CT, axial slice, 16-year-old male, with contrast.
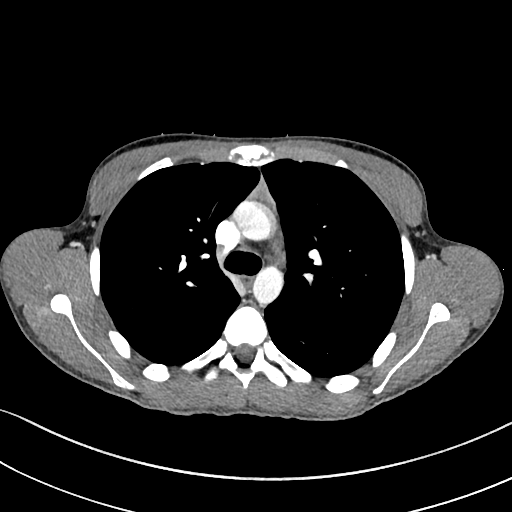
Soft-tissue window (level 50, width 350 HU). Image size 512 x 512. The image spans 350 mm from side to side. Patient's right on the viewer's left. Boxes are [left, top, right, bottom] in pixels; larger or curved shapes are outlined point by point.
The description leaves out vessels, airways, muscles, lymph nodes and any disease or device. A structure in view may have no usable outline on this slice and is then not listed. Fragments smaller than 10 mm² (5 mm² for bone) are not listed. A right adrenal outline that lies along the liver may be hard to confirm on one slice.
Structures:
- Right lung: outline 214,162 254,168 259,178 216,225 213,233 217,266 231,283 239,302 210,347 182,363 159,363 130,344 106,308 100,289 102,234 122,199 149,174 172,166 203,166 with a hole 204,251 210,256 201,260 197,255 with a hole 181,253 186,255 188,265 177,274 with a hole 188,279 197,287 188,287 185,284
- Spinal canal: [235, 344, 253, 363]
- Esophagus: [240, 276, 255, 294]
- Thymus: outline 261,172 268,192 274,201 275,207 261,199 253,197 247,198 247,196 258,184
- Left lung: outline 284,159 348,170 377,197 399,234 403,259 403,293 399,307 387,333 370,357 347,373 331,376 311,373 285,355 268,331 264,312 284,288 288,255 278,207 262,167 with a hole 314,247 322,257 321,266 315,266 307,257 307,252 with a hole 305,271 314,275 311,285 302,275
- Bones: outline 57,294 65,295 70,301 73,320 81,336 117,374 133,386 132,388 117,385 114,382 106,366 80,340 70,319 65,314 55,312 51,308 50,302 52,298; [90, 249, 99, 294]; [109, 331, 129, 357]; outline 164,158 169,158 171,164 157,168 139,178 143,171; [143, 364, 168, 381]; outline 219,340 224,341 226,343 226,349 222,355 215,357 204,365 197,368 195,367 189,370 183,367 188,362 206,352; [206, 371, 215, 379]; outline 270,341 286,358 307,372 310,379 306,382 295,381 279,363 273,359 269,359 264,352 263,358 278,370 285,378 286,384 284,386 279,386 270,380 262,370 259,370 254,373 245,388 242,382 231,371 227,368 220,367 219,363 226,354 229,353 236,365 235,369 238,373 250,373 252,371 251,365 258,349 263,349 264,343; [224, 306, 266, 345]; [230, 145, 271, 165]; [326, 375, 358, 393]; [336, 160, 346, 166]; outline 391,333 395,335 394,344 385,359 379,365 374,366 374,354 385,338; outline 437,302 443,304 447,308 450,314 449,319 433,323 428,328 421,343 413,354 393,372 388,378 381,391 374,393 374,390 381,385 390,370 418,342 428,322 431,307; [402, 236, 414, 292]
- Skin surface: outline 173,133 228,137 325,136 360,142 390,154 419,180 433,228 445,238 480,250 496,265 503,293 495,317 469,348 424,383 364,413 340,420 310,421 245,413 169,413 143,407 77,379 45,357 20,329 1,293 1,252 25,232 72,221 84,205 93,173 115,150 142,138